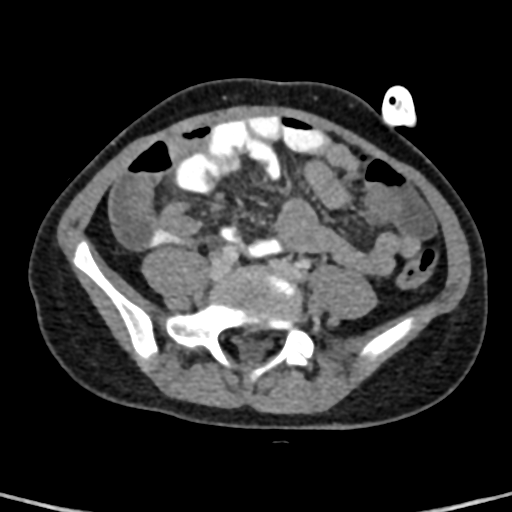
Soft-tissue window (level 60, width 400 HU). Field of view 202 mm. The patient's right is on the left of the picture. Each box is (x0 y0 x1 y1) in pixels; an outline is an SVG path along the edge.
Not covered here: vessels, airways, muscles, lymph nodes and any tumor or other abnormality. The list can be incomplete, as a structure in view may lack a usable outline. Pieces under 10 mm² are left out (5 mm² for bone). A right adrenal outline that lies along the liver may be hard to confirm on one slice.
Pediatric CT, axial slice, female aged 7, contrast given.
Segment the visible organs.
- Small intestine: outline M270 114L306 120L350 150L358 168L348 170L335 166L333 170L353 197L351 203L339 209L327 207L302 170L306 161L316 157L295 151L282 140H276L272 145L281 170L278 181L270 177L261 163L243 152L239 156L240 167L223 177L209 193L181 189L163 177L153 189L155 213L159 214L170 202H187L191 207L184 213L204 223L196 234L198 236L215 235L221 226L234 225L247 244L254 239L270 237L282 204L289 198L300 197L312 207L324 225L362 252H370L378 235L385 231L405 233L419 243L418 249L409 257L397 252L393 269L386 275H379L343 265L328 252L292 251L251 259L234 243H202L191 247L164 244L133 251L117 240L109 218L110 190L124 167L142 149L162 136L195 126Z
- Large intestine: outline M360 153L387 161L409 181L436 220L437 229L430 238H417L394 225L375 226L367 220L363 205L364 168L358 158Z; outline M430 246L435 247L438 250L439 254L429 277L415 287L407 289L399 287L396 284V278L405 265L421 249Z
- Bones: outline M82 243L87 246L95 264L109 283L127 300L147 315L151 323L156 347L154 352L149 356H142L134 347L124 319L112 299L91 277L76 265L74 260L76 251Z; outline M212 305L239 310L247 318L242 323L227 327L219 333L217 340L225 358L224 362L218 360L203 345L188 346L178 342L169 333L167 328L170 319L176 316L192 315Z; (272 278 292 293); (272 320 288 327); (272 330 312 364); outline M405 320H408L410 322V326L401 337L386 349L377 354L373 355L366 353L365 348L372 340Z
- Skin surface: outline M240 77L321 82L354 94L420 149L467 207L479 232L487 262L489 317L483 346L471 370L459 386L438 403L404 419L363 429L264 431L218 427L105 401L77 385L48 350L34 311L28 266L42 219L62 187L113 138L162 100L195 84Z